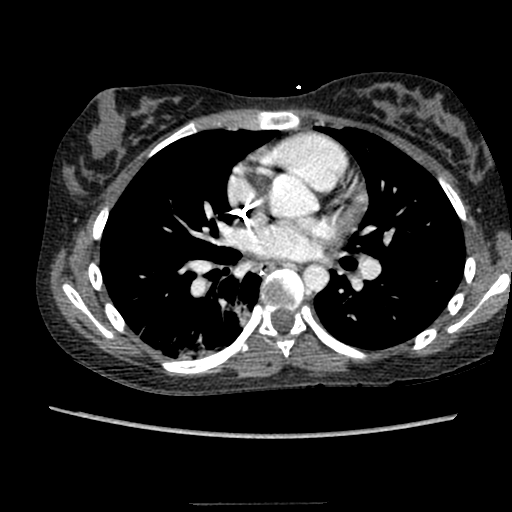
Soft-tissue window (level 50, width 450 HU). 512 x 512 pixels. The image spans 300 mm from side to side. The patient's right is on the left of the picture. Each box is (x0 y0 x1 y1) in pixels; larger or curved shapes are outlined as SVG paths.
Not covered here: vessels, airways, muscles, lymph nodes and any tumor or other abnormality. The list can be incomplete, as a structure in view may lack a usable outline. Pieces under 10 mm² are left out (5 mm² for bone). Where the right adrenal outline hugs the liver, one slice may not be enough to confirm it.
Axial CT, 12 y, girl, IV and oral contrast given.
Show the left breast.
Outline M371 73L426 78L439 82L453 93L485 144L497 171L500 190L493 202L488 205L479 203L440 161L402 135L371 121L327 111L312 103V98L322 87Z.
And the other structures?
- Right breast: outline M158 85L217 90L225 104L219 111L186 121L156 138L128 161L86 208L73 211L55 204L50 196V182L56 155L66 134L91 102L107 89Z
- Right lung: outline M209 130H271L274 135L232 165L225 183L229 208L222 212L231 216L228 222L221 219L211 203L204 199L201 205L207 224L195 229L174 211L172 200L167 199L170 215L189 235L240 254L235 262L229 263L188 259L175 273L178 276L192 274L189 284L192 298L206 297L214 283L207 277L212 270L225 271L214 285L216 293L220 283L229 277L237 281L239 290L245 276L251 273L259 277L257 298L250 304L237 293L233 299L210 295L209 299L219 307L221 324L226 326V313L230 312L240 331L230 343H219L213 347L207 345L204 335L199 332L178 347L173 355H168L165 349L176 341V335L164 345L155 347L142 338L146 326L136 332L115 305L100 267L102 238L110 213L142 167L172 143Z with a hole M162 225L170 227L174 232L172 234L165 232L161 228Z
- Heart: outline M308 131L319 132L335 140L348 153L365 182L367 206L332 259L326 263L261 257L248 241L242 218L228 213L232 208L228 196L230 174L238 163L259 148Z
- Esophagus: (258 261 281 276)
- Spinal canal: (271 309 294 330)
- Left lung: outline M327 128L363 130L409 157L439 185L463 235V271L444 307L413 336L380 349L359 347L340 340L326 328L314 305L316 296L330 283L331 272L343 276L354 292H360L366 282L375 280L382 272L380 260L363 251L359 243L354 245V250L349 249L354 235L370 237L378 227L374 223L362 225L370 205L366 178L350 150L325 132Z with a hole M380 179L386 181L383 192L379 191Z with a hole M404 205L408 207L396 218L394 214Z with a hole M393 225L396 232L386 248L380 236Z with a hole M349 311L358 318L356 322L345 316Z; (341 256 356 269)
- Bones: outline M65 284L69 285L77 292L91 315L105 329L112 333L111 337H106L91 319L74 305L64 291L63 286Z; (88 264 101 289); (93 210 107 238); outline M107 304H110L118 312L123 320L122 329L120 331L113 326L107 316L105 311Z; outline M191 123L194 125L195 131L175 139L150 155L151 151L158 144Z; outline M258 305L263 310L268 305L275 308L270 313V321L272 327L276 331L275 335L266 333L263 334L259 330L263 323L262 316L243 342L247 349L244 350L240 348L220 364L207 370L195 373L172 372L165 368L164 364L168 362L201 359L217 353L231 345L243 331L254 308Z; (259 112 298 129); outline M284 268H289L293 270L302 282L303 296L298 303L296 302L294 295L282 282L283 280L281 278H274L271 281L266 282V277L268 275L274 271Z; (277 340 293 356); (290 314 305 334); outline M304 306L309 308L311 316L314 321L328 335L342 344L357 350L362 355L356 358L352 357L337 352L324 343L304 318L301 312Z; (414 329 435 349); outline M440 179H442L456 193L465 211L464 219L457 213L442 187Z; outline M504 273L508 275L507 287L502 292L491 295L484 300L465 322L455 331H448V328L451 325L459 322L478 306L484 295L497 279Z; (448 294 463 314); (464 258 475 282)
- Skin surface: outline M364 72L415 74L448 87L487 147L510 211L511 282L510 302L505 308L495 343L484 357L434 379L406 380L378 387L311 386L221 395H165L113 381L75 361L54 340L42 318L36 297V269L49 202L50 173L60 141L95 96L122 86L192 84L246 97H282L307 92L333 80Z